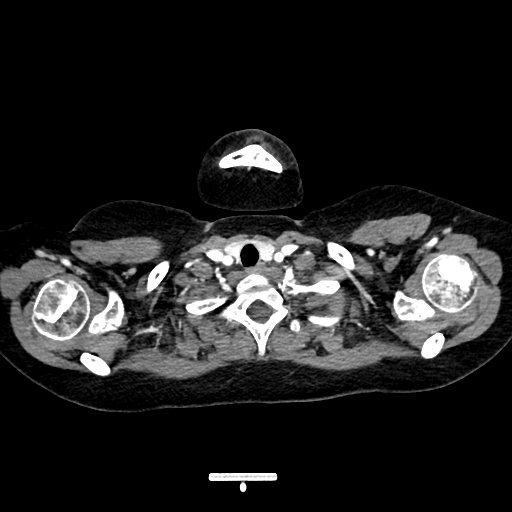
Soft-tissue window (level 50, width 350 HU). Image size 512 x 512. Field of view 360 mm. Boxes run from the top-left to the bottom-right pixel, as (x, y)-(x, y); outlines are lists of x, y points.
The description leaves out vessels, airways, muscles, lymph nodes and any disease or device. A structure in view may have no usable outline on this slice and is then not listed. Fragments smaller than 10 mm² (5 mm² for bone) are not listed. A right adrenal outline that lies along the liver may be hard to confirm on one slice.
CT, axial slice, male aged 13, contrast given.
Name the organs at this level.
Vertebral canal and esophagus.
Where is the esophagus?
At (245, 266)-(263, 272).
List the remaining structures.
- Vertebral canal: (248, 300)-(270, 321)
- Bone: outline (55, 279) (75, 281) (83, 288) (88, 298) (89, 315) (83, 326) (67, 340) (55, 339) (41, 333) (34, 326) (32, 320) (34, 303) (40, 291); (81, 353)-(109, 375); outline (111, 293) (114, 293) (121, 301) (123, 307) (121, 321) (118, 325) (111, 329) (94, 333) (90, 330) (92, 320) (96, 315) (105, 309) (108, 304); (148, 262)-(167, 289); (187, 298)-(223, 313); outline (252, 144) (260, 146) (274, 157) (280, 164) (281, 169) (279, 171) (273, 171) (253, 165) (235, 165) (230, 167) (222, 167) (220, 165) (220, 161) (222, 158) (228, 154); outline (252, 274) (262, 276) (266, 282) (253, 285) (245, 292) (250, 294) (266, 291) (272, 288) (281, 297) (281, 304) (287, 311) (270, 331) (263, 350) (260, 350) (254, 335) (242, 323) (224, 315) (226, 309) (240, 294) (238, 290) (239, 284) with a hole (256, 298) (262, 299) (276, 310) (264, 324) (259, 324) (251, 320) (245, 313) (246, 308); (290, 280)-(338, 293); (292, 321)-(299, 330); (311, 317)-(335, 325); (328, 243)-(353, 268); (394, 292)-(433, 319); outline (441, 255) (456, 256) (462, 262) (467, 263) (476, 272) (480, 280) (480, 290) (477, 297) (472, 303) (454, 313) (444, 311) (434, 305) (427, 298) (422, 284) (426, 268) (435, 258); (422, 333)-(443, 357)
- Body surface (skin): outline (246, 129) (267, 132) (292, 152) (303, 186) (302, 198) (295, 210) (297, 214) (374, 186) (400, 185) (510, 220) (510, 343) (461, 379) (426, 391) (374, 392) (316, 401) (230, 403) (131, 413) (93, 409) (68, 401) (35, 383) (0, 356) (1, 228) (32, 222) (66, 230) (94, 208) (119, 200) (152, 202) (201, 218) (212, 218) (216, 211) (198, 193) (200, 164) (218, 139)